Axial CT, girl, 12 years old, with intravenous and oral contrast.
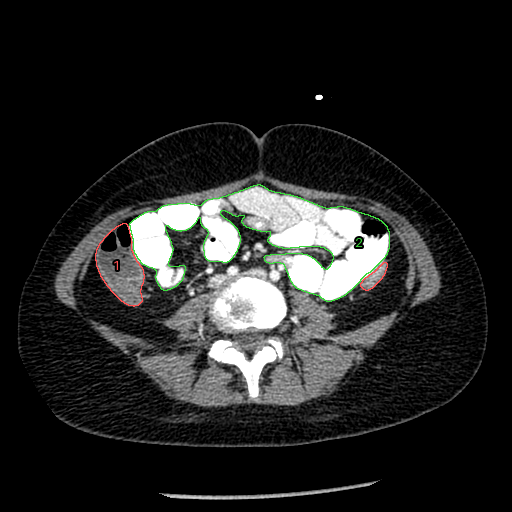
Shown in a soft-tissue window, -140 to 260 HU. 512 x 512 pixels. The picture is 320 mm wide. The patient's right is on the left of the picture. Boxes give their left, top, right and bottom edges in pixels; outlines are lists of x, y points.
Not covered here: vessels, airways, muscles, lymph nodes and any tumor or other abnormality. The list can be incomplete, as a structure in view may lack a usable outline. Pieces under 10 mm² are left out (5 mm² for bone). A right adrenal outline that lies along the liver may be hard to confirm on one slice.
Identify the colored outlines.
1: large intestine
2: small intestine
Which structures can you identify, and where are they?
[{"structure": "large intestine", "location": ["outline (122, 223) (126, 223) (128, 226) (132, 242) (131, 249) (144, 274) (140, 290) (142, 301) (134, 306) (124, 303) (110, 290) (100, 276) (95, 260) (95, 253) (99, 243) (112, 229)", "outline (383, 262) (387, 263) (387, 267) (382, 278) (372, 288) (368, 290) (363, 289) (360, 286) (362, 280) (373, 272)"], "area": "about 12.0 cm² on this slice"},
{"structure": "small intestine", "location": ["outline (257, 184) (326, 208) (343, 206) (378, 218) (389, 231) (387, 254) (345, 295) (326, 301) (296, 288) (282, 263) (269, 263) (263, 257) (302, 253) (326, 269) (333, 258) (328, 250) (319, 246) (282, 248) (272, 245) (267, 241) (269, 231) (246, 227) (241, 222) (243, 215) (235, 216) (222, 210) (220, 213) (240, 235) (233, 257) (227, 262) (205, 258) (203, 243) (208, 232) (199, 217) (186, 230) (175, 230) (166, 225) (173, 248) (168, 264) (184, 265) (185, 270) (176, 286) (161, 289) (155, 278) (156, 271) (142, 264) (134, 253) (129, 223) (144, 212) (155, 211) (163, 205) (200, 205) (207, 199)"], "area": "about 61.2 cm² on this slice"},
{"structure": "skeleton", "location": ["outline (271, 339) (280, 343) (282, 347) (282, 356) (279, 357) (277, 355) (273, 361) (265, 363) (262, 367) (257, 384) (258, 394) (255, 397) (250, 395) (246, 378) (235, 364) (218, 361) (209, 355) (212, 345) (215, 342) (218, 340) (227, 340) (232, 343) (230, 346) (231, 347) (241, 352) (247, 361) (251, 361) (264, 346) (273, 347) (268, 341)", "outline (240, 278) (262, 279) (281, 293) (286, 309) (285, 315) (276, 325) (271, 328) (248, 326) (243, 329) (236, 329) (226, 325) (227, 322) (220, 315) (216, 316) (213, 313) (216, 299) (226, 288)"]},
{"structure": "outer skin contour", "location": ["outline (212, 122) (238, 124) (255, 132) (285, 124) (310, 124) (341, 132) (391, 161) (448, 215) (477, 264) (487, 307) (487, 338) (481, 363) (470, 381) (451, 400) (430, 413) (394, 427) (356, 437) (292, 447) (193, 448) (129, 443) (76, 429) (53, 411) (24, 363) (16, 336) (20, 295) (42, 245) (71, 205) (124, 158) (161, 136)"]}]